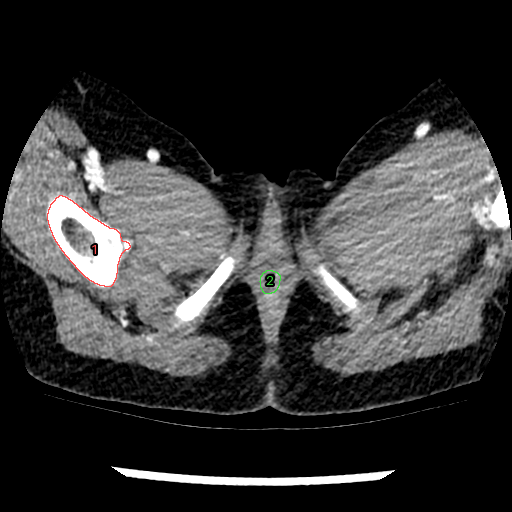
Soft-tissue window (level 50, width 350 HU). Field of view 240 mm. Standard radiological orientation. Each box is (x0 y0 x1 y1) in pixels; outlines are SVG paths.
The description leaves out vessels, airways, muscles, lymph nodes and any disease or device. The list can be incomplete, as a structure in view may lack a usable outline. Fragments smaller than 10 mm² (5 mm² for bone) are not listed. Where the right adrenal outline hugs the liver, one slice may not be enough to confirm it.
Axial CT image, 7 y, girl, contrast-enhanced.
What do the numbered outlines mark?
1: right proximal femur
2: rectum
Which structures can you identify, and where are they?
Rectum: (259 270 280 293)
Right proximal femur: outline M59 195L67 197L94 218L116 229L121 239L129 243L130 247L119 258L116 278L111 286L99 285L85 277L55 241L48 224L47 213L50 204Z
Other bones: outline M228 257L233 260V266L227 277L197 315L192 319L182 320L176 315V309L178 306L193 295L209 279L219 265Z; outline M320 267H322L355 299V307L349 309L348 306L334 293L333 290L327 285L324 280V277L320 273Z; (490 189 509 227)
Outer skin contour: outline M84 75L99 78L126 94L152 116L182 134L212 165L223 169L252 170L271 177H281L301 169L329 172L367 130L420 91L432 85L448 90L481 136L510 203V302L482 371L465 385L416 401L326 416H295L269 410L223 416L149 409L83 397L38 379L20 353L1 301V208L20 157L38 122L60 92L75 78Z